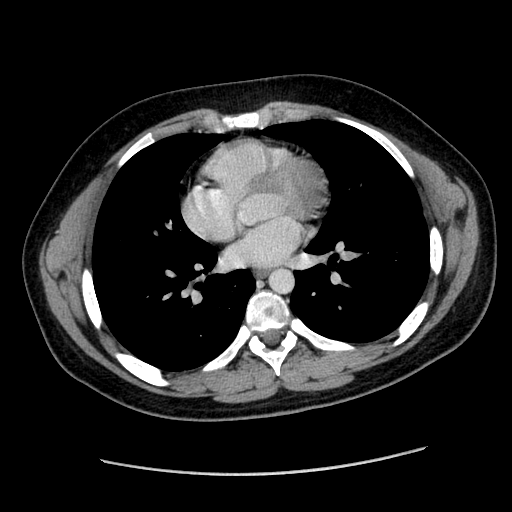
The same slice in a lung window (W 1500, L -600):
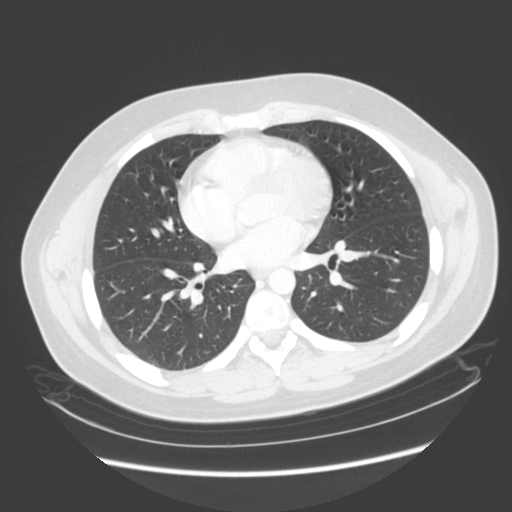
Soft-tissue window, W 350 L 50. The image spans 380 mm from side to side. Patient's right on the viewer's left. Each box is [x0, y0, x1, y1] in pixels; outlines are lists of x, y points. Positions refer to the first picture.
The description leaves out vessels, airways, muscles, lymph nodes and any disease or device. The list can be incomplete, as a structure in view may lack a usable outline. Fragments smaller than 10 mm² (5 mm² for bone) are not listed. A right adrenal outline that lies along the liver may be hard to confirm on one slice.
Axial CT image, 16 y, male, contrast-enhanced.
Structures:
[{"structure": "right lung", "location": ["outline 178,134 222,135 218,142 189,164 178,182 177,202 183,223 192,234 213,248 217,257 207,272 199,261 193,265 196,275 187,280 179,296 188,298 193,308 204,298 196,284 203,284 213,274 228,274 235,270 246,270 255,281 255,287 247,299 235,336 221,352 195,367 170,370 141,359 124,346 108,326 94,288 92,248 98,213 120,169 141,150 with a hole 170,217 174,228 172,231 163,225 with a hole 166,268 178,276 170,279 163,273 with a hole 168,291 174,294 163,302 161,297"], "area": "area 126.9 cm²"},
{"structure": "heart", "location": ["outline 242,137 272,138 300,146 317,161 326,180 325,205 307,241 290,257 269,265 247,265 221,255 194,233 182,212 184,199 209,155 220,144"], "area": "area 78.8 cm²"},
{"structure": "esophagus", "location": ["[253, 268, 268, 279]"]},
{"structure": "left lung", "location": ["outline 308,120 344,124 374,140 407,175 421,206 429,240 429,269 425,285 399,324 370,341 343,341 322,335 311,329 290,304 296,285 296,271 319,264 326,266 329,258 335,255 336,265 329,271 329,281 334,286 351,288 337,271 338,264 357,260 369,253 347,249 342,239 324,253 306,250 330,208 330,179 303,145 266,135 263,130 277,124"], "area": "area 115.9 cm²"},
{"structure": "vertebral canal", "location": ["[264, 328, 280, 344]"]},
{"structure": "bone", "location": ["outline 85,272 87,272 91,277 93,291 99,308 100,321 97,326 91,320 84,302 82,291 82,279", "outline 119,355 132,356 156,368 159,372 160,378 166,383 164,385 155,385 143,380 132,373 121,363 117,357", "outline 148,134 151,135 151,138 153,140 149,144 143,146 136,151 124,162 120,163 120,160 124,154 133,145", "outline 243,326 245,326 249,330 250,334 238,348 234,356 222,366 209,370 204,369 210,362 221,355 233,343 240,329", "[224, 113, 258, 126]", "outline 262,292 270,295 259,296 254,301 253,305 255,309 257,311 260,310 260,312 257,315 253,314 250,321 247,321 246,313 250,300 254,296", "outline 289,331 296,337 295,343 282,360 279,367 280,372 277,375 272,366 268,362 251,350 249,342 252,337 255,336 264,345 264,347 262,348 264,352 280,352 284,349 281,343", "outline 266,319 273,320 282,325 277,328 267,328 264,330 254,328 260,326", "[274, 296, 279, 298]", "outline 294,319 299,320 309,330 319,336 328,340 345,343 351,347 343,350 322,349 313,344 308,338 298,333 291,327 291,322", "outline 339,118 356,122 379,132 391,142 404,157 411,168 412,174 409,174 395,157 372,136 353,125 341,121", "outline 421,304 426,305 426,311 422,320 408,337 400,343 396,344 395,342 400,337 401,334 400,326 406,318", "[430, 228, 442, 272]"]},
{"structure": "body surface (skin)", "location": ["outline 289,74 334,76 387,95 435,130 477,170 493,206 497,242 493,291 478,325 451,352 388,387 334,405 273,417 234,421 167,419 125,407 75,379 57,362 42,335 22,271 28,230 64,165 101,124 140,100 195,86"]}]